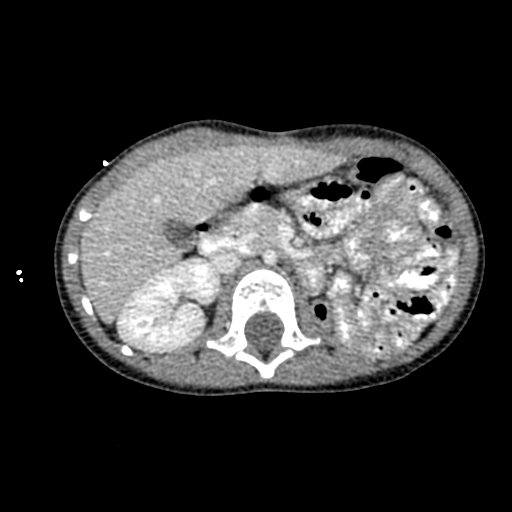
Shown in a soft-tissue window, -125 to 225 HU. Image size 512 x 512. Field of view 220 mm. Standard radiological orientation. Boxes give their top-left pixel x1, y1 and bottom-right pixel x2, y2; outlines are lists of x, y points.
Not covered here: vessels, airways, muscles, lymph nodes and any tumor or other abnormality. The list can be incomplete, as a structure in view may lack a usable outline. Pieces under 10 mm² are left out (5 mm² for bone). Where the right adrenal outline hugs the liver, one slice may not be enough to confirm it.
Axial CT image, 4 y, female, with intravenous and oral contrast.
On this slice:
| Organ or tissue | Where |
|---|---|
| Liver | outline [224, 146, 303, 147, 338, 154, 347, 161, 289, 185, 252, 185, 243, 201, 196, 224, 182, 217, 166, 216, 160, 224, 161, 235, 182, 257, 150, 274, 122, 300, 114, 321, 110, 324, 103, 322, 87, 293, 79, 261, 82, 231, 101, 201, 123, 179, 147, 162] |
| Right kidney | outline [193, 257, 210, 261, 219, 277, 219, 291, 211, 302, 202, 304, 193, 297, 187, 299, 203, 313, 201, 333, 188, 344, 168, 353, 145, 351, 123, 341, 116, 326, 123, 304, 154, 275] |
| Gallbladder | x1=162 y1=218 x2=196 y2=251 |
| Large intestine | x1=196 y1=222 x2=211 y2=231; x1=249 y1=186 x2=271 y2=202; x1=310 y1=299 x2=332 y2=333; x1=350 y1=154 x2=405 y2=186; x1=430 y1=220 x2=456 y2=243 |
| Duodenum | outline [223, 227, 241, 233, 258, 232, 272, 236, 288, 256, 299, 262, 317, 259, 321, 264, 324, 275, 324, 282, 320, 292, 315, 296, 309, 295, 304, 290, 288, 258, 272, 247, 263, 247, 249, 255, 240, 255, 232, 250, 215, 250, 203, 254, 200, 253, 198, 249, 198, 238, 200, 235] |
| Pancreas | x1=237 y1=204 x2=279 y2=234 |
| Spinal canal | x1=245 y1=313 x2=282 y2=348 |
| Small intestine | outline [396, 174, 420, 180, 443, 208, 444, 216, 431, 219, 425, 227, 440, 245, 457, 250, 459, 275, 442, 312, 419, 332, 407, 348, 387, 357, 366, 359, 348, 351, 338, 341, 334, 308, 326, 291, 328, 269, 310, 251, 307, 234, 285, 204, 284, 195, 291, 188, 327, 175, 336, 176, 355, 188, 368, 190] |
| Bones | x1=69 y1=255 x2=76 y2=262; x1=81 y1=212 x2=87 y2=219; x1=82 y1=297 x2=92 y2=314; x1=123 y1=347 x2=130 y2=353; outline [260, 269, 272, 271, 286, 281, 293, 297, 294, 316, 299, 331, 307, 339, 319, 339, 317, 343, 308, 344, 299, 350, 283, 346, 281, 339, 284, 324, 281, 318, 268, 308, 253, 313, 244, 324, 246, 345, 242, 351, 263, 364, 269, 364, 287, 350, 292, 352, 291, 356, 275, 367, 270, 377, 263, 377, 255, 366, 237, 359, 234, 353, 229, 356, 207, 345, 208, 341, 215, 342, 229, 331, 235, 289, 246, 275] |
| Skin surface | outline [200, 119, 226, 120, 272, 130, 333, 123, 370, 124, 404, 134, 433, 152, 467, 193, 479, 219, 484, 243, 484, 271, 477, 300, 455, 339, 432, 360, 399, 379, 364, 389, 329, 393, 181, 394, 133, 381, 97, 359, 71, 327, 56, 288, 54, 248, 64, 213, 82, 186, 125, 148, 164, 128] |